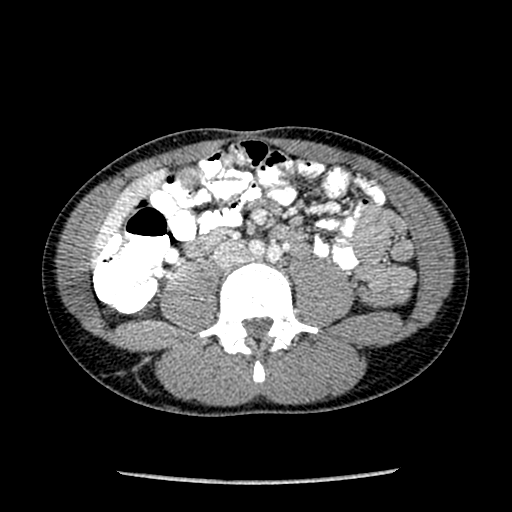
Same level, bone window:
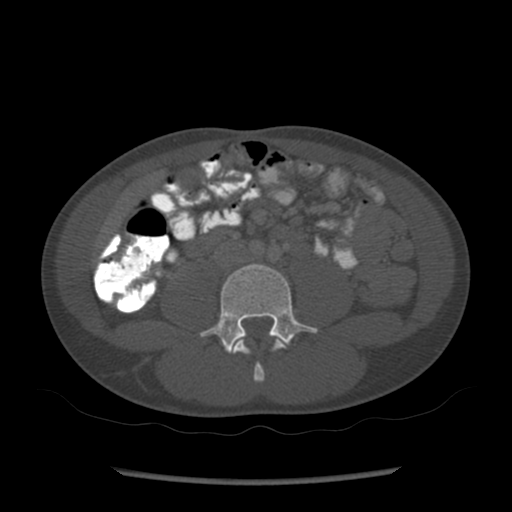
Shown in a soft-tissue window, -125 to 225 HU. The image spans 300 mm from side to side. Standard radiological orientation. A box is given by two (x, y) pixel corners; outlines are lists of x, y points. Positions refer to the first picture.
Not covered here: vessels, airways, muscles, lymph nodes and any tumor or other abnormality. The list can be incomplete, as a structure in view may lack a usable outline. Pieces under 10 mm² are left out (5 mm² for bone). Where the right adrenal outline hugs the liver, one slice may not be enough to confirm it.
Transverse CT slice, male aged 12, with intravenous and oral contrast.
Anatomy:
Liver: outline (162, 168) (166, 168) (166, 170) (161, 178) (130, 207) (108, 238) (97, 258) (92, 258) (92, 246) (97, 233) (107, 214) (124, 189) (136, 178). Gallbladder at (178, 167)-(199, 185). Small intestine: outline (245, 138) (263, 140) (308, 160) (360, 170) (382, 187) (385, 206) (404, 220) (413, 245) (413, 254) (407, 263) (414, 270) (416, 281) (405, 301) (399, 303) (386, 289) (370, 288) (328, 258) (313, 255) (298, 259) (291, 253) (288, 243) (268, 234) (269, 227) (283, 224) (301, 229) (301, 238) (309, 242) (313, 222) (340, 209) (339, 203) (322, 199) (311, 186) (301, 181) (296, 185) (299, 195) (287, 205) (264, 200) (245, 205) (242, 224) (229, 226) (207, 252) (201, 256) (189, 256) (184, 252) (183, 244) (176, 237) (166, 214) (150, 201) (150, 196) (168, 176) (177, 178) (185, 187) (193, 187) (200, 178) (198, 163) (201, 160). The large intestine is at outline (144, 197) (167, 220) (178, 253) (152, 299) (134, 313) (123, 313) (98, 298) (92, 286) (92, 273) (104, 249); (356, 286)-(394, 307). Skeleton: outline (251, 263) (273, 268) (286, 279) (294, 317) (300, 323) (315, 328) (315, 332) (299, 331) (285, 346) (274, 349) (275, 339) (269, 333) (273, 320) (266, 315) (247, 317) (242, 321) (245, 330) (244, 343) (249, 350) (247, 353) (230, 353) (217, 335) (200, 334) (214, 326) (219, 319) (220, 293) (228, 276); (254, 363)-(264, 381). The outer skin contour is at outline (281, 126) (322, 128) (370, 144) (413, 170) (446, 203) (465, 240) (469, 283) (461, 318) (445, 348) (426, 369) (404, 385) (356, 405) (315, 413) (223, 417) (182, 415) (135, 403) (103, 386) (65, 348) (44, 300) (42, 258) (48, 234) (60, 211) (75, 192) (103, 167) (160, 136) (196, 128) (255, 132).